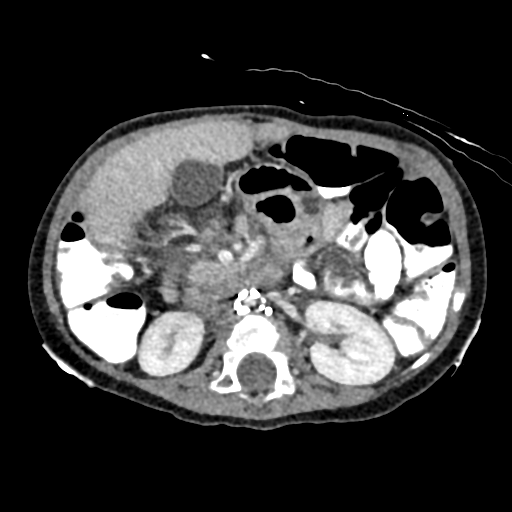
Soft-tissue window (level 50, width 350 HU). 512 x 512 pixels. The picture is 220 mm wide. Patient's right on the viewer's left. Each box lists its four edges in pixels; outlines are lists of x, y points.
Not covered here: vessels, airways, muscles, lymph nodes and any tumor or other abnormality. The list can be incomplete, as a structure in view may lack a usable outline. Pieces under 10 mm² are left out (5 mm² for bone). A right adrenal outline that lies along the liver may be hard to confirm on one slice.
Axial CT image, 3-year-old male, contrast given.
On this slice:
| Structure | Location |
|---|---|
| Spinal canal | outline (256, 353) (262, 354) (273, 363) (276, 370) (276, 374) (271, 386) (260, 391) (251, 391) (243, 387) (240, 383) (236, 374) (236, 370) (243, 358) (250, 354) |
| Liver | outline (210, 122) (274, 123) (285, 127) (288, 133) (278, 140) (255, 137) (243, 156) (225, 162) (201, 156) (182, 157) (169, 173) (165, 197) (120, 232) (108, 235) (88, 223) (78, 203) (80, 191) (112, 154) (140, 138) (170, 128) |
| Gallbladder | outline (186, 157) (211, 160) (219, 163) (223, 169) (221, 183) (217, 191) (210, 198) (197, 205) (182, 203) (170, 192) (170, 176) (172, 171) (177, 163) |
| Pancreas | outline (201, 260) (214, 261) (221, 264) (225, 268) (226, 274) (221, 283) (196, 283) (188, 277) (188, 271) (190, 267) |
| Duodenum | outline (260, 259) (270, 259) (279, 262) (284, 268) (283, 278) (275, 283) (242, 288) (206, 307) (193, 308) (185, 303) (182, 294) (189, 283) (220, 286) (227, 277) (249, 263) |
| Small intestine | outline (184, 254) (194, 254) (198, 257) (186, 270) (185, 274) (187, 282) (177, 301) (173, 303) (167, 303) (162, 298) (160, 292) (160, 273) (172, 259); outline (259, 162) (280, 164) (296, 171) (324, 200) (342, 198) (359, 184) (399, 166) (405, 167) (407, 176) (391, 189) (382, 208) (383, 223) (401, 252) (399, 285) (391, 300) (380, 306) (358, 305) (312, 293) (290, 279) (286, 266) (270, 250) (267, 231) (246, 210) (235, 191) (239, 173) |
| Large intestine | outline (78, 208) (96, 232) (124, 237) (133, 269) (132, 279) (145, 301) (146, 315) (135, 340) (136, 351) (123, 363) (111, 363) (96, 355) (71, 332) (66, 322) (55, 273) (55, 248) (63, 222); outline (293, 132) (376, 146) (397, 154) (401, 162) (384, 173) (353, 185) (340, 197) (322, 197) (304, 175) (287, 164) (270, 158) (266, 153) (270, 144) (285, 139); outline (416, 175) (431, 178) (443, 190) (456, 245) (456, 272) (439, 335) (422, 353) (401, 361) (380, 320) (403, 284) (402, 249) (384, 221) (384, 207) (395, 187) |
| Right kidney | outline (173, 311) (191, 312) (202, 320) (203, 340) (201, 347) (191, 362) (183, 369) (164, 375) (151, 375) (143, 369) (139, 362) (140, 340) (153, 320) (161, 314) |
| Left kidney | outline (318, 300) (339, 302) (357, 308) (382, 328) (393, 345) (394, 361) (391, 369) (381, 379) (366, 384) (346, 384) (326, 377) (314, 367) (309, 352) (315, 342) (338, 349) (347, 335) (317, 333) (308, 328) (305, 311) |
| Bones | outline (247, 315) (255, 315) (274, 326) (278, 337) (272, 350) (283, 354) (286, 358) (293, 384) (291, 393) (283, 393) (279, 397) (266, 399) (275, 390) (277, 369) (272, 359) (260, 351) (251, 351) (238, 362) (236, 368) (236, 376) (240, 385) (238, 391) (219, 392) (211, 388) (211, 383) (217, 380) (222, 373) (224, 355) (231, 350) (227, 341) (234, 326); left=453, top=292, right=464, bottom=310 |
| Skin surface | outline (228, 104) (276, 105) (309, 114) (358, 115) (396, 122) (437, 144) (461, 174) (477, 208) (485, 243) (487, 279) (481, 318) (459, 362) (397, 408) (360, 421) (298, 424) (272, 429) (197, 424) (94, 388) (63, 369) (46, 350) (29, 302) (28, 261) (40, 220) (67, 171) (100, 135) (125, 120) (163, 110) |